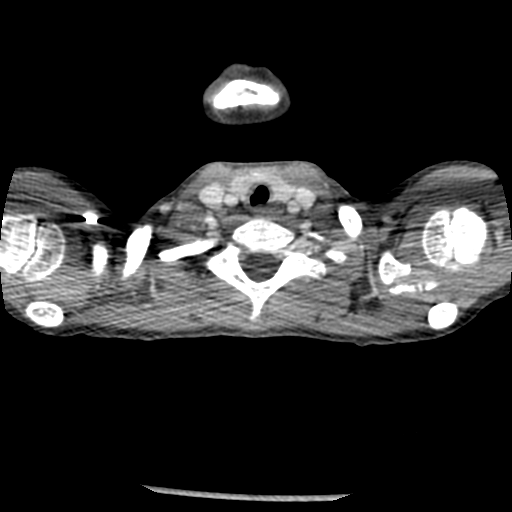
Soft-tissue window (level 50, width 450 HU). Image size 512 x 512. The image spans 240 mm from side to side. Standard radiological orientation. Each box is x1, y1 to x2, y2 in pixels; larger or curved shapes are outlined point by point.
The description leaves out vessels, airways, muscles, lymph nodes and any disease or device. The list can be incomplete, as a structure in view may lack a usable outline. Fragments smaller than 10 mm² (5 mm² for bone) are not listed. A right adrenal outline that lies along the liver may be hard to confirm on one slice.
Transverse CT slice, 6 y, male, IV and oral contrast given.
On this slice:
| Structure | Location |
|---|---|
| Spinal canal | x1=243 y1=251 x2=279 y2=282 |
| Esophagus | x1=254 y1=203 x2=282 y2=219 |
| Bones | outline [24, 214, 32, 215, 37, 227, 41, 222, 53, 222, 59, 227, 64, 237, 65, 245, 61, 262, 45, 277, 48, 279, 30, 281, 22, 275, 21, 269, 9, 274, 1, 266, 0, 245, 3, 220, 6, 216, 16, 217]; x1=26 y1=302 x2=63 y2=326; x1=93 y1=245 x2=107 y2=275; outline [144, 226, 149, 226, 151, 230, 149, 242, 145, 253, 135, 271, 124, 277, 123, 270, 127, 261, 126, 248, 128, 239, 135, 230, 138, 228, 142, 228]; outline [210, 239, 214, 240, 213, 245, 199, 253, 184, 255, 169, 262, 163, 261, 159, 255, 161, 252, 165, 250, 192, 243, 197, 240, 202, 241]; outline [259, 219, 276, 224, 292, 234, 292, 239, 281, 250, 297, 254, 309, 252, 306, 254, 307, 257, 322, 263, 325, 272, 319, 272, 317, 277, 301, 275, 292, 278, 271, 294, 255, 318, 251, 319, 253, 304, 250, 298, 218, 277, 207, 263, 231, 244, 239, 249, 238, 263, 250, 280, 259, 283, 273, 277, 286, 257, 281, 251, 262, 249, 253, 251, 233, 238, 237, 228, 251, 220]; x1=215 y1=81 x2=277 y2=107; x1=326 y1=249 x2=345 y2=261; x1=339 y1=206 x2=361 y2=238; outline [387, 252, 401, 264, 409, 264, 410, 268, 410, 272, 408, 274, 395, 277, 393, 281, 388, 284, 383, 282, 379, 272, 380, 260]; x1=389 y1=284 x2=415 y2=293; x1=418 y1=283 x2=421 y2=290; outline [463, 207, 482, 220, 485, 224, 486, 237, 476, 261, 470, 264, 460, 264, 459, 268, 455, 270, 447, 269, 429, 260, 422, 245, 423, 232, 426, 224, 437, 212, 447, 211, 451, 220, 453, 212]; x1=425 y1=281 x2=436 y2=289; x1=428 y1=302 x2=457 y2=328 |
| Skin surface | outline [279, 160, 313, 164, 347, 190, 366, 197, 380, 194, 416, 172, 441, 162, 461, 160, 485, 166, 497, 178, 510, 208, 510, 291, 446, 335, 382, 345, 303, 337, 213, 336, 136, 340, 55, 336, 21, 322, 2, 303, 1, 207, 12, 181, 21, 170, 41, 167, 59, 172, 84, 186, 115, 213, 133, 216, 205, 165]; outline [235, 61, 265, 65, 274, 72, 289, 90, 292, 99, 290, 110, 276, 120, 253, 125, 226, 126, 207, 119, 201, 107, 202, 91, 226, 65] |